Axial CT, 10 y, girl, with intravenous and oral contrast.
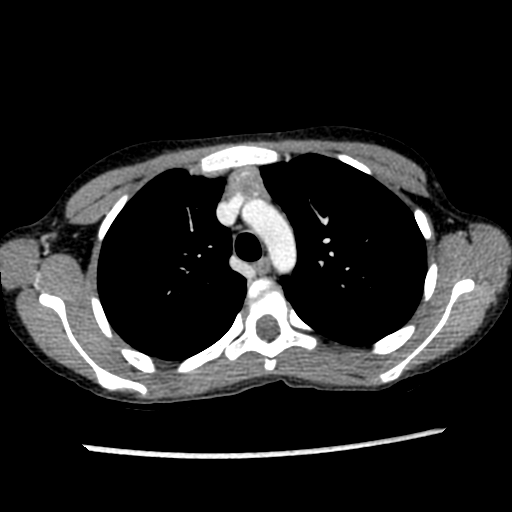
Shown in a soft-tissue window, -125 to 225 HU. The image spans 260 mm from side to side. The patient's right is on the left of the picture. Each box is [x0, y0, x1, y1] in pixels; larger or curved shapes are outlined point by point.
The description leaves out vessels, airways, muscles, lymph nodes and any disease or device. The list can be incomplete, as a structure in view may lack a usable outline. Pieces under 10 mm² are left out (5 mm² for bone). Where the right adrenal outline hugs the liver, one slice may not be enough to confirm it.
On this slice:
[{"structure": "right lung", "location": ["outline 169,170 183,170 190,176 207,180 222,180 223,189 215,205 215,218 231,236 227,265 245,279 243,301 228,329 210,345 182,359 150,355 130,344 108,320 98,291 100,252 112,223 150,181 with a hole 185,205 190,207 192,214 192,232 187,224"]},
{"structure": "thymus", "location": ["[225, 167, 263, 192]"]},
{"structure": "esophagus", "location": ["[253, 257, 270, 275]"]},
{"structure": "spinal canal", "location": ["[256, 316, 279, 338]"]},
{"structure": "left lung", "location": ["outline 306,154 337,160 370,176 404,204 423,238 425,276 419,301 400,327 372,343 352,345 320,333 299,316 280,282 282,278 290,277 296,267 296,235 287,214 267,189 260,171 264,166 287,163 with a hole 309,198 322,215 330,217 326,226 319,222 308,205"]},
{"structure": "skeleton", "location": ["outline 42,294 55,296 63,302 67,323 72,335 87,356 97,366 115,376 141,384 145,388 145,392 142,393 130,387 109,388 103,386 100,383 97,374 92,366 70,341 64,324 58,313 54,309 40,302 39,299", "[92, 300, 110, 336]", "outline 123,197 125,198 123,206 116,214 104,234 100,237 99,231 102,223 113,207", "[123, 350, 152, 371]", "outline 274,292 278,293 285,303 287,320 290,320 290,312 293,311 306,325 304,328 290,324 290,327 295,332 312,338 315,341 313,347 291,345 272,357 254,350 247,350 234,359 230,359 223,350 216,357 191,370 183,371 180,368 186,360 217,342 230,329 239,315 243,327 232,340 237,340 245,331 245,322 251,307 with a hole 265,313 271,314 280,326 280,335 271,343 261,340 255,332 255,321", "[202, 146, 276, 170]", "[249, 280, 265, 295]", "[265, 360, 275, 369]", "[340, 156, 369, 172]", "outline 409,326 413,329 413,331 410,336 396,349 388,353 378,353 375,351 376,346 380,340 390,334", "outline 465,279 469,279 473,282 473,288 469,291 461,293 456,298 451,305 449,314 444,324 436,334 406,363 399,374 392,379 384,381 381,376 405,360 426,340 434,330 450,302 454,286 458,282", "[415, 211, 430, 237]", "[425, 266, 436, 298]"]},
{"structure": "outer skin contour", "location": ["outline 320,125 365,128 403,142 428,163 457,206 510,231 510,299 489,331 468,351 431,371 375,391 318,391 273,384 213,399 133,404 106,399 82,389 47,368 18,339 1,300 1,234 44,214 87,167 112,152 140,142"]}]